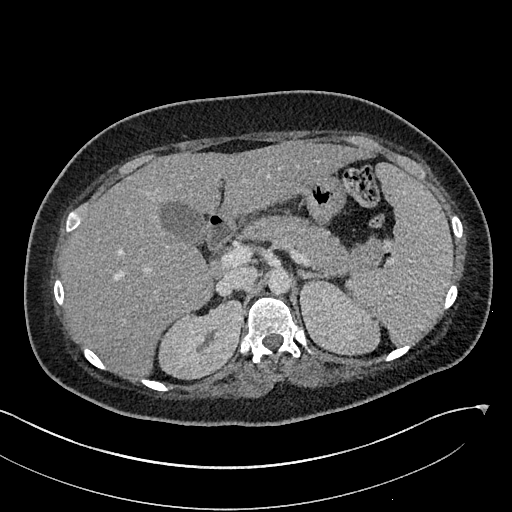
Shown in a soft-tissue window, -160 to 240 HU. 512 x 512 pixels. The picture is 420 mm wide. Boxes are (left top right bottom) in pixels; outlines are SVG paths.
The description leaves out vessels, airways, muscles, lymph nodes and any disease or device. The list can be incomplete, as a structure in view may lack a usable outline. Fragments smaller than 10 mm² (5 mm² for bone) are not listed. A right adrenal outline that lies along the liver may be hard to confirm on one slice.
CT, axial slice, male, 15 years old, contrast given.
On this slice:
Liver at outline M286 143L346 145L374 153L338 167L293 197L238 217L217 211L204 212L177 198L157 202L154 208L157 224L181 242L194 246L202 257L213 283L209 300L201 307L182 314L166 327L155 346L150 371L143 377H131L113 369L76 339L66 315L61 257L69 237L97 200L142 166L164 156L238 154Z. Gallbladder at (156 200 205 245). The right kidney is at outline M231 299L240 302L242 319L237 345L229 359L211 373L194 379H179L167 374L159 363L160 345L167 330L187 313L202 317L219 304Z. Duodenum: (206 212 236 250); (209 260 222 279). The pancreas is at outline M265 215H287L307 219L337 237L350 253L368 238L375 237L383 245L385 252L375 269L328 277L315 270L308 257L286 241L278 238L250 239L243 235L242 231L249 222Z. Spinal canal at (262 334 282 350). Left adrenal gland: (299 271 324 280). Left kidney at outline M310 280L326 281L336 286L358 302L376 320L379 327V342L372 351L344 355L324 349L313 341L306 329L299 301L303 285Z. The stomach is at (302 175 346 225). Large intestine at (341 163 380 207); (368 213 384 229). Spleen at outline M381 162L401 168L431 191L444 212L452 239L453 272L441 314L423 336L404 346L395 345L386 328L345 287L348 276L379 269L393 249L394 213L376 175V165Z. Skeleton: (54 281 63 303); (67 211 82 230); outline M86 349L90 350L97 356L103 365L102 368L94 365L87 359L84 353Z; outline M142 380L159 382L166 389H154L146 385Z; outline M262 298L281 301L289 310L291 319L297 329L303 332L305 344L300 342L295 335L291 339L299 350L297 357L287 350H279L284 338L280 333L273 332H266L261 340L262 345L271 352L267 354L263 353L259 361L255 362L252 359L254 354L251 346L241 351V345L249 332V311Z; outline M405 346H408V348L401 355L389 360L386 358L394 350Z; outline M452 286H454L456 289V296L453 302L446 307V297L448 291Z; (452 217 462 236). The outer skin contour is at outline M284 90L337 92L382 106L428 136L461 171L483 212L493 259L489 311L471 350L446 369L360 405L292 423L258 427L181 425L130 417L101 407L57 383L42 368L30 343L24 313V270L34 219L60 172L94 136L138 112L186 100Z.